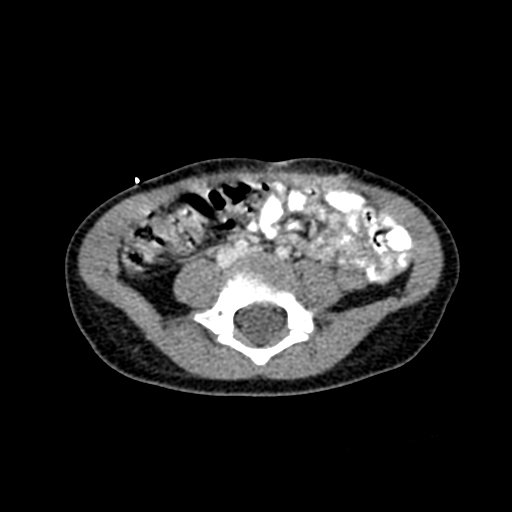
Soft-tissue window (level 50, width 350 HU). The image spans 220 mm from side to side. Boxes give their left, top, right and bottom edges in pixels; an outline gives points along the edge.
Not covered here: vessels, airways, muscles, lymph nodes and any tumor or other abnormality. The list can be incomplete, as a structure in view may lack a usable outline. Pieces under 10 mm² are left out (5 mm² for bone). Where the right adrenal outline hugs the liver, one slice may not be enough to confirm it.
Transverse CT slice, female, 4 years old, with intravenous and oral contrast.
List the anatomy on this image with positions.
Small intestine: outline (275, 182) (351, 191) (368, 198) (409, 233) (412, 253) (408, 265) (393, 277) (373, 283) (365, 272) (358, 269) (325, 262) (299, 248) (256, 237) (247, 226) (264, 207)
Large intestine: outline (233, 178) (262, 181) (268, 189) (261, 207) (244, 225) (225, 239) (191, 255) (167, 260) (138, 278) (130, 276) (120, 259) (120, 247) (126, 233) (142, 215) (188, 189); left=337, top=269, right=367, bottom=289
Bones: outline (245, 266) (259, 274) (265, 284) (274, 285) (279, 280) (287, 279) (294, 299) (311, 314) (313, 328) (307, 334) (307, 338) (285, 347) (263, 364) (255, 363) (241, 351) (222, 343) (218, 340) (218, 334) (194, 318) (197, 314) (210, 310) (220, 300) (228, 280) with a hole (253, 301) (275, 302) (284, 307) (288, 313) (290, 333) (272, 347) (249, 348) (232, 337) (234, 312)
Skin surface: outline (222, 157) (340, 160) (377, 172) (427, 203) (451, 233) (459, 267) (447, 307) (421, 350) (398, 367) (354, 383) (314, 393) (273, 397) (214, 396) (167, 389) (132, 379) (104, 362) (82, 334) (68, 300) (65, 261) (75, 231) (94, 209) (122, 190) (181, 166)